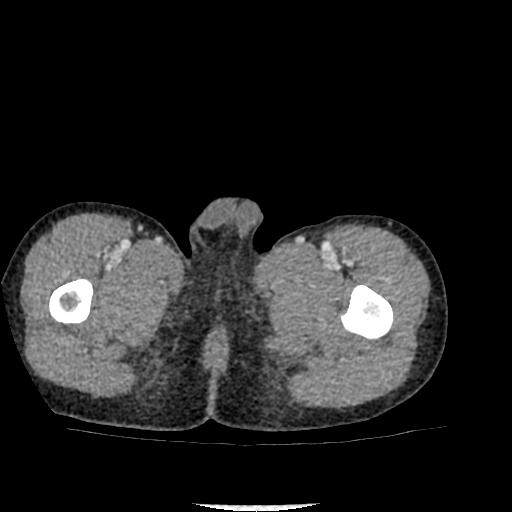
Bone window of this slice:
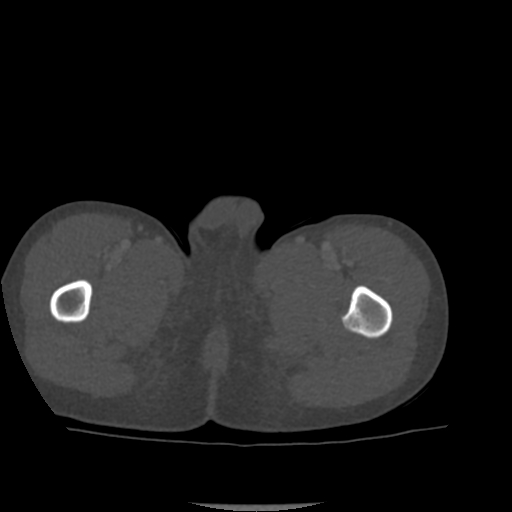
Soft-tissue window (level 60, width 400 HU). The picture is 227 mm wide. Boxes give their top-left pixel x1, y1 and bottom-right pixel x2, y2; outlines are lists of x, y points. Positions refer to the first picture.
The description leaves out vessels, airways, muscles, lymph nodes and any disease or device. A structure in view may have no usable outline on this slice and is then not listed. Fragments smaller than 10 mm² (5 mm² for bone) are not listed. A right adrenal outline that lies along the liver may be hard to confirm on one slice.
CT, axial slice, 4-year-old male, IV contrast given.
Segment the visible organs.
| Organ or tissue | Where |
|---|---|
| Gonad (testis) | x1=199 y1=198 x2=259 y2=231 |
| Bones | x1=49 y1=279 x2=92 y2=323; x1=341 y1=285 x2=393 y2=338 |
| Skin surface | outline [243, 196, 254, 199, 261, 207, 264, 220, 260, 223, 260, 234, 266, 241, 344, 215, 385, 217, 412, 230, 425, 243, 437, 263, 447, 304, 445, 342, 428, 380, 405, 401, 376, 417, 343, 426, 298, 432, 259, 432, 217, 424, 177, 432, 140, 431, 85, 423, 52, 407, 23, 360, 1, 303, 4, 298, 1, 272, 29, 229, 61, 206, 103, 202, 142, 212, 173, 233, 182, 234, 213, 201] |